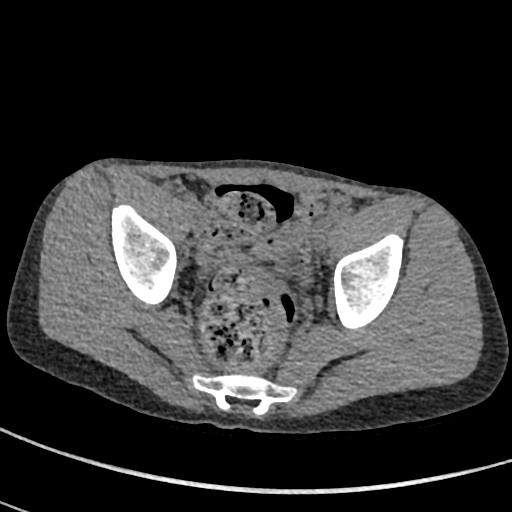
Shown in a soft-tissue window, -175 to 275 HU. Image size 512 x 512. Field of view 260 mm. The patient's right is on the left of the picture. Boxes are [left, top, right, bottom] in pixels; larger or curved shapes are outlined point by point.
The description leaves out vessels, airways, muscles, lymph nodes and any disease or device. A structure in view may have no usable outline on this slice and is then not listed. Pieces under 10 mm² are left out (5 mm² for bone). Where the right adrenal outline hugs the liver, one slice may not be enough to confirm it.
CT, axial slice, 8 y, male.
Outlined structures:
[{"structure": "large intestine", "location": ["outline 224,182 270,182 297,192 330,190 351,198 349,205 328,208 311,223 309,243 314,282 311,290 260,263 226,263 216,266 205,276 200,275 194,257 196,244 213,212 203,195 209,187"]},
{"structure": "rectum", "location": ["outline 230,264 269,268 287,279 295,291 298,314 287,346 277,364 262,373 217,371 208,365 202,353 198,331 202,293 209,275"]},
{"structure": "skeleton", "location": ["outline 120,205 130,206 174,247 176,266 172,284 166,296 155,304 147,303 136,296 118,267 112,242 112,211", "outline 195,375 203,378 231,375 253,376 278,386 294,388 295,393 287,401 272,402 262,414 257,414 253,410 260,404 261,400 259,398 238,397 236,395 226,394 224,399 229,407 223,409 216,403 216,398 212,394 194,386 193,378", "outline 390,234 402,240 401,263 392,294 383,309 371,321 357,328 346,327 341,322 335,301 336,266 345,256 367,248"]},
{"structure": "outer skin contour", "location": ["outline 106,158 263,160 311,168 370,184 405,188 430,197 459,221 481,255 510,334 509,366 494,390 467,409 377,429 315,434 262,433 161,419 118,405 35,368 16,353 6,330 6,309 26,237 43,200 62,179 90,162"]}]